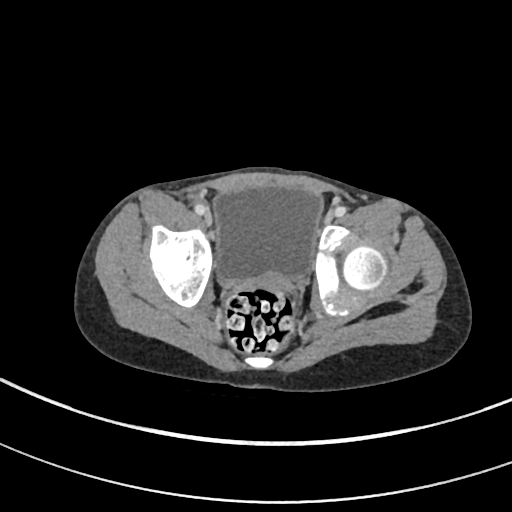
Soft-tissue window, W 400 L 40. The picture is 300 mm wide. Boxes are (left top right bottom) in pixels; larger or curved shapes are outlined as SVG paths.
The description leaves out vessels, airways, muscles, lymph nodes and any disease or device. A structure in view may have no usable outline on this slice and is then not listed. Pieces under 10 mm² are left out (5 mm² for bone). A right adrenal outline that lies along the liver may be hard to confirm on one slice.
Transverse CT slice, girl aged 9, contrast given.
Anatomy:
The urinary bladder is at outline M262 184L300 186L313 190L322 199L309 272L304 278L294 280L269 274L224 285L216 267L214 197L233 188Z; about 32.3 cm² on this slice. Rectum: outline M255 287L280 288L295 298V332L287 348L280 353L239 354L231 348L226 339L223 313L227 298L240 290Z; about 15.2 cm² on this slice. Uterus and cervix at (252 277 289 288). Left femoral head: (343 246 386 290); about 5.5 cm² on this slice. The other bones are at outline M155 226H162L173 232L198 230L209 245L211 253L209 275L201 296L189 307L179 304L164 291L152 268L150 247L152 230Z; (247 358 270 367); (316 253 337 297); (320 226 347 249); (326 305 333 313). Outer skin contour: outline M251 166L321 174L400 200L431 220L449 242L469 293L471 324L460 349L439 367L407 379L372 387L317 393L244 390L186 381L128 367L97 350L76 322L74 287L84 250L106 214L124 197L150 184Z.